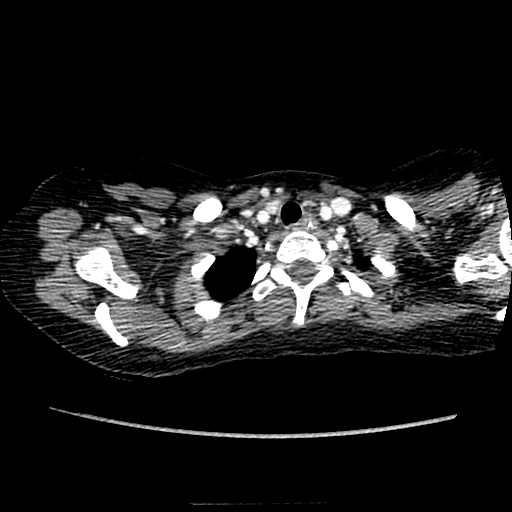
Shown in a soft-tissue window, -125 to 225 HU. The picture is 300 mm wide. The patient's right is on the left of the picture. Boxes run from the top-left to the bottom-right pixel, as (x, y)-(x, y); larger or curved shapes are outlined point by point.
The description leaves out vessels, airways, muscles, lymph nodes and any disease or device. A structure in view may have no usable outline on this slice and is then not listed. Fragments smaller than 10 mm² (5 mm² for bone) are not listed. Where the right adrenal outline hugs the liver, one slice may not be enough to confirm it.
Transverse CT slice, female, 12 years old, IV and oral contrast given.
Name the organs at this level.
Vertebral canal, right lung and esophagus.
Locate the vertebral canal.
At (288, 259)-(315, 280).
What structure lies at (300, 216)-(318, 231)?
Esophagus.
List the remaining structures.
- Right lung: (206, 250)-(253, 299); (282, 204)-(291, 222)
- Bone: outline (97, 248) (103, 248) (107, 251) (111, 259) (114, 272) (121, 280) (131, 285) (135, 289) (135, 295) (133, 297) (121, 297) (102, 285) (89, 281) (80, 275) (77, 269) (78, 261) (83, 256); outline (101, 304) (104, 304) (107, 307) (110, 319) (114, 327) (126, 340) (125, 344) (120, 345) (115, 342) (96, 319) (96, 309); (192, 255)-(213, 278); (194, 198)-(221, 221); (196, 300)-(218, 319); outline (296, 231) (306, 232) (317, 240) (325, 254) (327, 263) (332, 269) (331, 276) (310, 291) (301, 324) (294, 321) (296, 295) (293, 289) (288, 285) (277, 282) (269, 272) (264, 278) (273, 284) (273, 288) (260, 299) (255, 299) (253, 296) (257, 285) (254, 277) (258, 269) (264, 264) (271, 268) (281, 267) (290, 280) (300, 288) (304, 288) (317, 274) (319, 267) (317, 262) (305, 257) (283, 262) (277, 257) (278, 250) (284, 239); (328, 241)-(336, 249); outline (347, 272) (354, 274) (365, 282) (369, 287) (371, 293) (369, 295) (364, 295) (355, 290) (351, 290) (348, 294) (345, 294) (340, 288) (340, 285) (348, 280) (346, 276); (372, 256)-(393, 276); (386, 196)-(413, 227); (454, 254)-(506, 282); (497, 310)-(503, 318); (500, 220)-(511, 264)
- Body surface (skin): outline (446, 148) (465, 148) (485, 155) (495, 168) (510, 209) (511, 282) (507, 299) (510, 302) (495, 342) (481, 353) (462, 357) (371, 351) (295, 354) (231, 361) (170, 377) (138, 377) (95, 367) (69, 353) (19, 313) (1, 294) (1, 226) (46, 179) (69, 168) (120, 158) (155, 158) (226, 178) (274, 170) (306, 170) (358, 179) (380, 174) (423, 154)